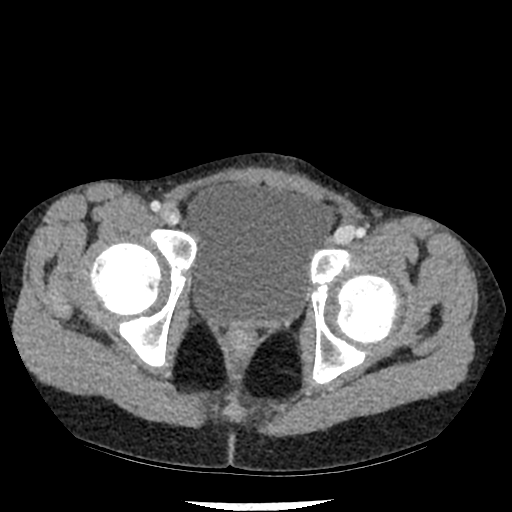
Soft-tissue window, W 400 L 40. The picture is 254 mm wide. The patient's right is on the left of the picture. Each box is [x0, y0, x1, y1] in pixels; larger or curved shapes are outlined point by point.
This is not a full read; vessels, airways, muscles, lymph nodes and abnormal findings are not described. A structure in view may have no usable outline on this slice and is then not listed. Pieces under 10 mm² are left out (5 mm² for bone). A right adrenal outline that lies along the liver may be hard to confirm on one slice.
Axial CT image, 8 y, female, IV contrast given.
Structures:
Urinary bladder: outline 222,183 277,188 319,200 335,209 335,222 310,259 307,298 298,315 285,319 220,321 203,316 194,306 193,283 199,243 188,224 186,210 199,191
Rectum: [224, 328, 258, 371]
Uterus and cervix: [238, 320, 281, 327]
Right femoral head: outline 121,243 135,244 147,250 155,258 159,268 158,291 155,299 147,308 132,314 115,313 105,307 95,293 91,281 92,266 97,256 106,248
Left femoral head: outline 363,275 377,276 389,282 393,286 399,302 397,318 391,331 384,339 372,343 359,342 350,338 342,331 337,321 340,290 352,278
Other bones: outline 155,230 183,232 194,241 196,247 191,263 186,269 180,271 185,280 171,313 164,362 159,366 145,362 119,331 120,324 123,322 140,317 150,317 159,312 167,303 171,290 172,267 151,237; outline 328,249 345,251 348,254 349,264 347,266 345,264 330,281 324,283 327,286 323,310 324,323 336,338 363,352 364,358 361,363 329,381 318,383 313,377 316,322 312,294 321,284 312,281 311,264 315,254
Outer skin contour: outline 257,152 286,154 305,160 373,200 443,224 479,252 501,292 503,316 489,358 475,385 447,424 430,439 391,455 330,469 260,472 183,467 130,457 84,441 51,408 22,359 1,300 1,244 35,206 69,188 98,180 155,178 213,160